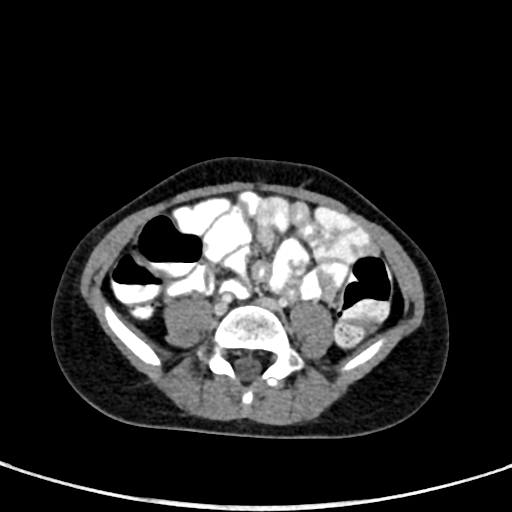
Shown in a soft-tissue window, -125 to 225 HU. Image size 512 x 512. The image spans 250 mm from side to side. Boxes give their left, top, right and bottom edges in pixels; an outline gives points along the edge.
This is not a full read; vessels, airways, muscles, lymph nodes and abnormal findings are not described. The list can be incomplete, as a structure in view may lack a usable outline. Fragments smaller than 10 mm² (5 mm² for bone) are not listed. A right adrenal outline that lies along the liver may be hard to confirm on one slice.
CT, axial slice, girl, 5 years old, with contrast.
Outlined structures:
Large intestine at outline (157, 213) (168, 214) (182, 232) (198, 235) (204, 249) (190, 272) (165, 286) (155, 315) (144, 322) (137, 320) (115, 299) (109, 285) (109, 274) (143, 223); outline (366, 254) (381, 256) (388, 266) (392, 286) (391, 306) (386, 319) (374, 332) (353, 349) (345, 350) (338, 346) (333, 338) (337, 321) (336, 308) (354, 261). Small intestine: outline (245, 190) (267, 198) (283, 197) (291, 203) (304, 201) (313, 209) (325, 207) (341, 212) (373, 240) (379, 252) (361, 253) (353, 259) (330, 307) (319, 298) (288, 302) (283, 295) (271, 293) (264, 281) (255, 281) (251, 286) (251, 296) (246, 299) (226, 291) (169, 296) (167, 287) (188, 276) (198, 266) (206, 249) (198, 232) (184, 230) (178, 225) (172, 209) (218, 196) (228, 197) (235, 204). Bones: outline (108, 309) (135, 336) (150, 348) (157, 357) (158, 362) (156, 364) (149, 363) (143, 360) (133, 352) (114, 332) (106, 318) (106, 310); left=210, top=354, right=233, bottom=375; outline (249, 306) (264, 309) (277, 319) (285, 333) (288, 345) (303, 361) (301, 368) (292, 370) (273, 384) (264, 377) (264, 373) (277, 359) (277, 355) (273, 351) (262, 348) (222, 347) (216, 340) (218, 327) (228, 314) (237, 308); left=346, top=343, right=379, bottom=368. Skin surface: outline (223, 157) (284, 160) (321, 168) (373, 203) (427, 257) (443, 291) (449, 344) (437, 386) (412, 415) (387, 429) (357, 437) (273, 439) (218, 435) (139, 427) (117, 421) (90, 405) (68, 382) (54, 352) (51, 318) (60, 278) (78, 243) (106, 217) (172, 174) (196, 163).